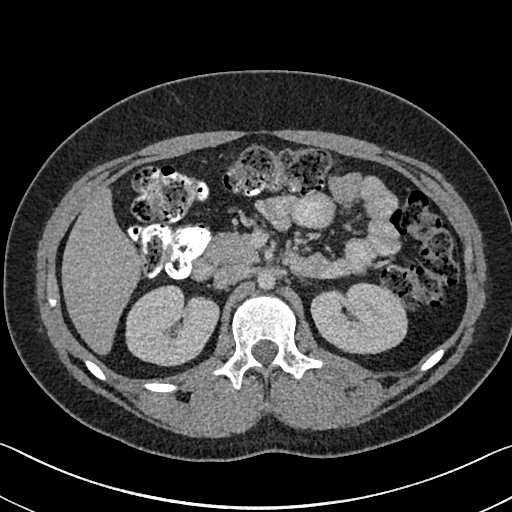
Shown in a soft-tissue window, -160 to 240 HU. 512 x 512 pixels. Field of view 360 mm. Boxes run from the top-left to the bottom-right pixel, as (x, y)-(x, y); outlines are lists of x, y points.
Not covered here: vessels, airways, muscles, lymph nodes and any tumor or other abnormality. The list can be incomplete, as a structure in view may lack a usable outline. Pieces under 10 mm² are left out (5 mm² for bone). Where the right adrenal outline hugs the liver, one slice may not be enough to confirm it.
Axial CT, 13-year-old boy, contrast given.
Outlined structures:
Liver: outline (104, 189) (111, 190) (115, 221) (138, 253) (141, 274) (121, 313) (111, 349) (107, 355) (101, 356) (84, 342) (70, 317) (63, 293) (62, 262) (68, 238) (81, 212); area 42.1 cm²
Large bowel: outline (161, 163) (172, 164) (180, 173) (202, 179) (209, 188) (204, 202) (195, 200) (186, 215) (173, 223) (174, 226) (208, 224) (211, 230) (208, 242) (201, 253) (190, 260) (189, 274) (182, 279) (174, 278) (163, 268) (155, 277) (146, 278) (139, 249) (126, 232) (138, 223) (130, 212) (130, 205) (137, 196) (130, 184) (131, 173); outline (255, 142) (275, 153) (285, 147) (292, 150) (328, 150) (331, 153) (331, 168) (325, 175) (324, 188) (310, 190) (304, 196) (296, 195) (285, 188) (275, 195) (264, 191) (254, 197) (230, 193) (221, 184) (220, 174) (235, 161) (246, 146); outline (414, 189) (428, 196) (428, 209) (441, 216) (443, 227) (452, 235) (452, 255) (459, 264) (460, 283) (448, 295) (447, 305) (411, 313) (395, 294) (380, 283) (379, 274) (388, 264) (409, 265) (420, 257) (418, 248) (421, 243) (409, 235) (402, 237) (388, 220); area 86.0 cm²
Right kidney: outline (165, 285) (177, 286) (184, 299) (179, 319) (167, 329) (167, 335) (171, 339) (176, 338) (184, 327) (190, 299) (199, 297) (211, 300) (219, 311) (216, 323) (200, 353) (175, 366) (140, 359) (130, 351) (126, 342) (126, 320) (133, 305) (148, 291); area 26.6 cm²
Duodenum: (190, 255)-(215, 282); area 2.7 cm²
Pancreas: (204, 233)-(260, 265); area 6.9 cm²
Vertebral canal: (252, 339)-(277, 364)
Small bowel: outline (349, 172) (376, 176) (395, 194) (399, 201) (388, 215) (387, 222) (401, 238) (401, 246) (392, 256) (375, 258) (368, 273) (360, 277) (297, 277) (290, 269) (286, 251) (290, 249) (305, 257) (318, 250) (327, 261) (340, 259) (350, 239) (366, 235) (369, 217) (363, 201) (359, 199) (355, 203) (350, 215) (338, 215) (327, 229) (318, 231) (292, 224) (286, 233) (274, 229) (256, 210) (254, 202) (259, 198) (277, 196) (283, 191) (298, 198) (312, 191) (331, 197) (328, 175) (343, 176); area 41.0 cm²
Left kidney: outline (357, 283) (379, 286) (402, 305) (407, 319) (407, 331) (402, 340) (390, 349) (376, 353) (345, 351) (329, 342) (316, 326) (310, 310) (312, 301) (322, 293) (343, 294); area 26.0 cm²
Bone: (86, 361)-(104, 379); (146, 383)-(174, 392); outline (261, 297) (277, 299) (291, 311) (295, 320) (293, 332) (295, 347) (307, 358) (322, 363) (320, 367) (307, 368) (297, 378) (279, 364) (273, 363) (279, 350) (278, 345) (271, 339) (261, 337) (250, 348) (252, 356) (260, 365) (247, 368) (241, 377) (240, 386) (236, 388) (226, 374) (214, 372) (221, 369) (235, 352) (236, 342) (232, 323) (236, 312) (246, 301); (422, 350)-(442, 369)
Body surface (skin): outline (232, 70) (296, 70) (338, 76) (381, 88) (415, 104) (446, 126) (474, 154) (510, 210) (510, 344) (467, 399) (424, 431) (376, 449) (341, 457) (262, 453) (231, 461) (171, 459) (131, 447) (81, 423) (43, 390) (20, 359) (2, 309) (2, 258) (18, 206) (42, 165) (73, 132) (115, 103) (172, 80)